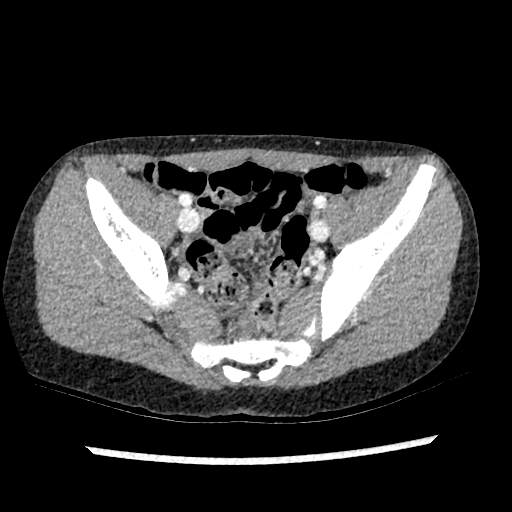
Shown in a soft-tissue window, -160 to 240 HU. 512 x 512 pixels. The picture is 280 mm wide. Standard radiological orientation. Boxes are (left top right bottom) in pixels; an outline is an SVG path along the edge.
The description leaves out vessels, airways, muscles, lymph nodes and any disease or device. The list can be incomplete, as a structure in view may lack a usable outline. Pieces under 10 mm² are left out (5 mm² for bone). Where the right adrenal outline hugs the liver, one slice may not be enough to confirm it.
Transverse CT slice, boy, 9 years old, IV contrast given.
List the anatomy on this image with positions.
Large intestine: (142 159 207 195); outline M297 212L307 216L312 247L301 268L299 284L281 304L273 328L263 329L248 311L225 312L217 308L185 263L181 255L183 244L192 237L207 240L225 252L241 274L250 280L264 270L276 250L280 224Z; (304 160 370 195)
Small intestine: outline M247 160L275 170L298 173L307 198L303 207L287 214L273 231L260 238L249 254L236 258L202 233L196 198L206 192L210 172Z
Rectum: (230 313 259 337)
Bones: outline M89 178L100 182L122 213L160 247L168 278L165 295L161 299L148 296L136 285L101 236L89 207L85 186Z; outline M262 339L280 342H296L302 339L309 345L310 351L303 362L295 366L285 364L276 376L265 381L261 380L258 374L262 370L274 366L278 361L275 357L255 363H246L225 356L216 363L204 367L192 357L191 353L196 343L223 346L231 345L235 341H259Z; (223 366 249 382); (304 318 315 336); outline M422 164L433 166L435 171L418 218L381 265L363 294L365 297L357 302L355 309L338 329L323 340L321 292L333 271L334 259L347 244L366 237L391 215Z
Skin surface: outline M188 134H291L390 141L420 146L442 158L469 198L479 244V282L475 304L467 326L451 352L424 377L387 397L341 411L294 418L162 415L93 397L36 377L26 366L14 338L1 298L0 278L16 224L32 190L61 156L83 144L128 136Z